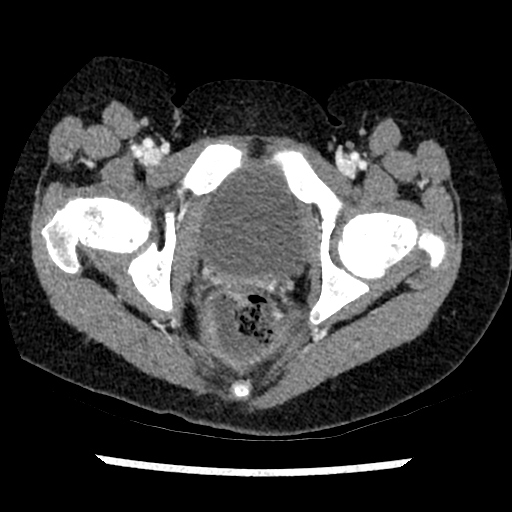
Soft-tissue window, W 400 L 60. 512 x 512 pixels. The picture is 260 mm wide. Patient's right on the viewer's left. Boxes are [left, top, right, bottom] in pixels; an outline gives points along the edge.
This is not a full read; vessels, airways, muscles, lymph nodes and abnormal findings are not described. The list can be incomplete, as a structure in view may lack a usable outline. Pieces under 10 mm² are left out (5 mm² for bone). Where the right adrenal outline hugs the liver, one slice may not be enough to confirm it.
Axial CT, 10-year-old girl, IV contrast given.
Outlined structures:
| Organ or tissue | Where |
|---|---|
| Urinary bladder | outline 250,162 279,166 291,198 303,249 304,269 297,275 243,277 206,265 200,257 202,227 212,198 234,173 |
| Rectum | outline 223,285 252,287 265,292 279,305 284,316 285,333 280,349 270,359 244,373 233,371 218,360 210,351 204,336 205,297 212,289 |
| Uterus and cervix | outline 219,273 247,279 273,280 276,283 276,287 271,292 259,287 243,284 215,283 215,277 |
| Right proximal femur | outline 100,196 121,200 140,211 147,223 148,244 136,253 115,252 80,244 77,249 79,269 75,273 68,273 50,258 41,230 70,200 |
| Left proximal femur | outline 374,211 406,216 435,233 446,246 446,255 441,265 437,269 431,269 430,255 416,248 378,279 361,278 349,272 337,252 340,233 354,216 |
| Other bones | outline 169,212 173,214 176,241 169,275 172,307 166,311 151,304 139,292 128,272 128,268 131,262 152,243 155,244 159,252 163,249 165,244 166,214; [183, 144, 241, 194]; [234, 385, 248, 396]; outline 284,151 299,152 341,203 329,235 328,253 336,267 368,287 366,292 316,324 311,321 310,313 319,299 322,286 319,247 323,218 315,202 302,201 290,189 282,165 274,158 279,152 |
| Skin surface | outline 107,56 130,58 156,66 182,90 218,80 256,79 281,82 321,97 348,82 384,78 424,84 458,103 474,124 489,153 510,211 510,291 468,355 437,384 389,411 334,429 283,437 220,431 153,413 69,383 29,362 16,343 1,300 1,211 22,153 46,110 84,67 |